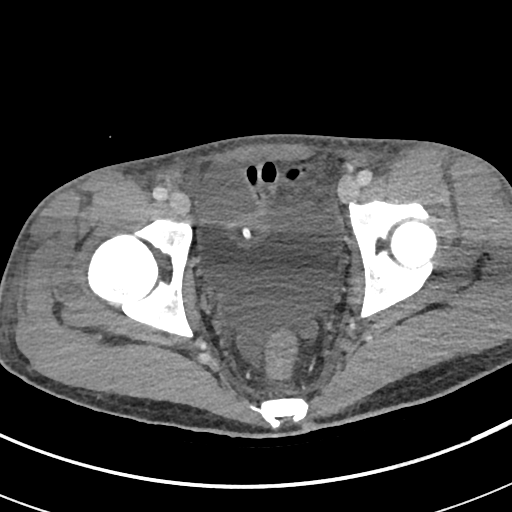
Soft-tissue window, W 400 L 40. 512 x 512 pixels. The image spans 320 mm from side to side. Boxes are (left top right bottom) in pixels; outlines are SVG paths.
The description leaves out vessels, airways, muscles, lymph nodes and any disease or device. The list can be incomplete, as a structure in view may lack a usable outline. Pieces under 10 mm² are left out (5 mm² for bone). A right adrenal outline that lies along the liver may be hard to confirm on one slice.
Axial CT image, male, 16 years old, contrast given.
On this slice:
Small intestine at outline M267 159L273 160L282 172L287 168L300 163L313 164L315 167L309 175L298 181L290 185L278 186L271 207L265 213H259L242 170L248 164Z. Urinary bladder at (225 218 268 249). The rectum is at (264 327 298 380). The right femoral head is at outline M124 234L136 238L148 249L157 268V274L150 290L140 299L130 303L116 302L103 297L94 291L89 280L90 263L96 250L111 238Z. Left femoral head: (391 221 436 266). Other bones at outline M157 219L186 223L191 229V240L181 286L184 313L192 333L189 337L135 320L122 309L124 304L133 303L148 296L160 282L169 285L172 280V257L135 233Z; outline M282 398H299L303 400L308 407L305 415L301 419L296 421L294 420V417L292 415L276 416L275 418L279 422V424L274 427L258 411L251 407L252 406L260 409L264 402L268 400Z; outline M375 200L393 204L418 203L428 216L417 222L409 217L394 223L384 238L378 236L375 239L374 253L377 255L386 252L398 265L402 263L419 267L429 261L432 268L417 291L363 317L361 311L365 294V271L351 224L349 204L352 202L363 205Z. Skin surface: outline M258 134H317L436 142L483 159L508 179L511 184L510 367L427 403L304 435L275 439H236L101 413L46 393L1 367V270L24 223L42 200L60 186L98 168Z.